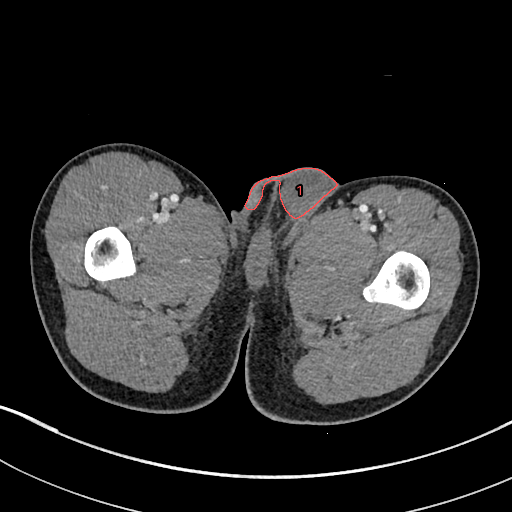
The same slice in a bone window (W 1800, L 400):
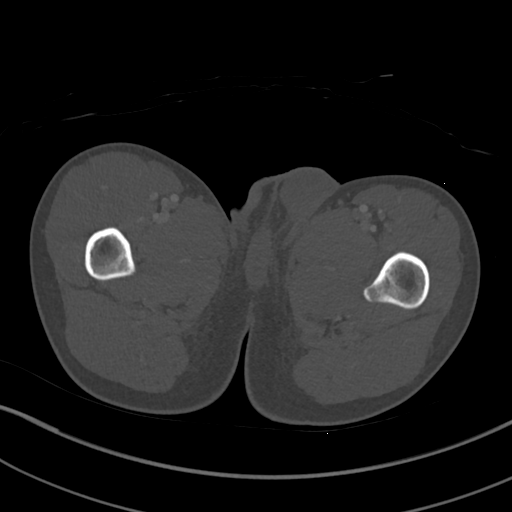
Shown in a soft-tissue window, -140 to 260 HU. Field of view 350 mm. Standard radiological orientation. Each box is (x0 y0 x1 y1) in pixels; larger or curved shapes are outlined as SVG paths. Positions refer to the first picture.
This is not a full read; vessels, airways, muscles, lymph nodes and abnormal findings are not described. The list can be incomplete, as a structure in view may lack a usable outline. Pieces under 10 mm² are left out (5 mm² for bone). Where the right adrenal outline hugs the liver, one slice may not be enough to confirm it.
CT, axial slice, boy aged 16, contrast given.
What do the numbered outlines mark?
1: gonad (testis)
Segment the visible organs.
Gonad (testis): outline M301 168L321 170L332 178L337 185L312 208L297 218L292 217L285 210L280 199V183L278 180H271L264 185L262 196L254 209H247L245 207L244 205L250 191L258 181Z
Bones: (84 226 135 281); outline M397 252H408L418 257L429 272L427 296L420 305L412 309H405L390 303L369 301L364 296V289L375 279L385 261Z
Skin surface: outline M111 143L149 148L177 162L194 174L228 211L241 206L258 181L298 168H315L340 182L376 176H409L435 184L461 207L477 245L479 283L465 331L442 365L413 394L380 413L347 423L308 425L271 419L253 405L239 375L213 401L191 411L152 413L99 399L69 375L50 343L34 296L30 236L40 200L56 173L78 154Z